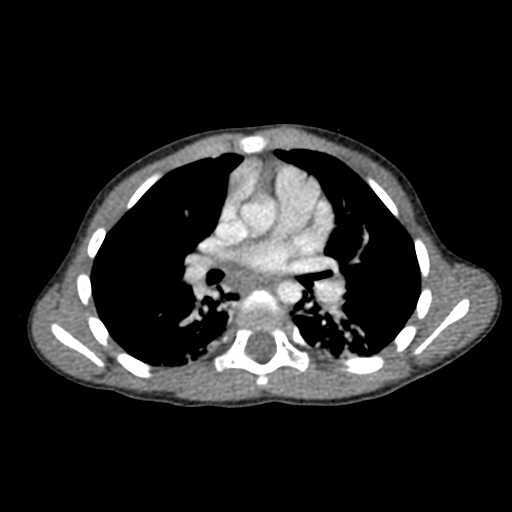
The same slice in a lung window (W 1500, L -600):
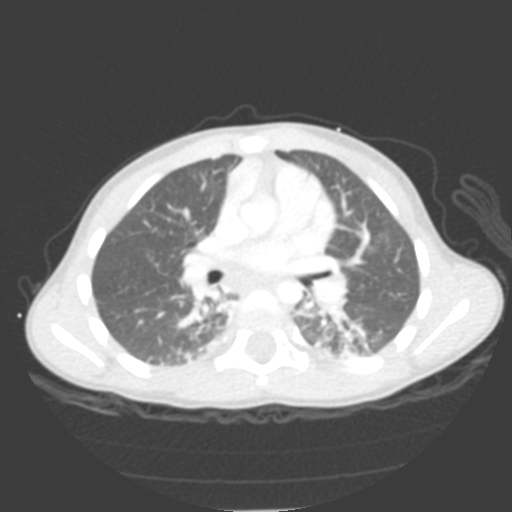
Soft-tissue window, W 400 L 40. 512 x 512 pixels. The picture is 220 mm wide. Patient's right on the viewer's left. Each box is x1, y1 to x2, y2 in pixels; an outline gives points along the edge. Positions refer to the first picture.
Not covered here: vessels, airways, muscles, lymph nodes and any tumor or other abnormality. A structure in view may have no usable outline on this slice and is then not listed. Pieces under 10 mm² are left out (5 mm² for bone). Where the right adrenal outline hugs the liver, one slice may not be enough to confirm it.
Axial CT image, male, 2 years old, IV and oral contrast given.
Structures:
- Right lung: outline [223, 154, 236, 154, 241, 160, 228, 174, 225, 196, 213, 230, 183, 258, 182, 281, 191, 290, 193, 308, 180, 325, 200, 321, 210, 310, 224, 313, 225, 323, 220, 334, 200, 347, 194, 356, 187, 354, 183, 363, 154, 365, 123, 348, 100, 318, 92, 294, 94, 260, 109, 231, 166, 174, 192, 162]; x1=207 y1=270 x2=222 y2=283
- Heart: outline [275, 166, 304, 172, 324, 193, 332, 225, 322, 250, 313, 263, 276, 273, 252, 272, 223, 263, 213, 253, 211, 239, 226, 204, 253, 175]
- Esophagus: x1=228 y1=271 x2=271 y2=289
- Spinal canal: x1=246 y1=331 x2=275 y2=360
- Left lung: outline [279, 150, 319, 152, 344, 164, 367, 185, 411, 239, 419, 271, 419, 294, 413, 310, 396, 335, 375, 352, 368, 346, 366, 333, 349, 319, 343, 308, 348, 289, 340, 268, 342, 263, 326, 253, 334, 230, 341, 227, 336, 221, 334, 206, 319, 180, 306, 169, 280, 158, 277, 155] with a hole [363, 224, 370, 239, 360, 256, 361, 261, 348, 266, 345, 263, 361, 243]; x1=295 y1=316 x2=324 y2=344; x1=326 y1=329 x2=341 y2=350; x1=354 y1=340 x2=363 y2=351
- Skeleton: outline [53, 324, 59, 326, 92, 352, 101, 361, 102, 365, 98, 365, 86, 355, 66, 345, 58, 339, 52, 330]; x1=77 y1=275 x2=90 y2=303; x1=87 y1=229 x2=105 y2=256; x1=89 y1=317 x2=107 y2=344; x1=118 y1=354 x2=149 y2=377; outline [154, 176, 157, 177, 156, 179, 139, 198, 131, 206, 128, 207, 128, 203, 135, 192, 148, 179]; outline [240, 330, 248, 330, 250, 332, 243, 352, 256, 363, 264, 365, 275, 355, 277, 346, 273, 332, 279, 330, 285, 335, 287, 341, 295, 349, 306, 354, 308, 359, 307, 366, 304, 370, 300, 370, 290, 365, 281, 365, 274, 370, 263, 374, 267, 379, 263, 384, 257, 382, 260, 377, 259, 374, 241, 367, 223, 367, 219, 370, 216, 367, 216, 359, 225, 355, 230, 350, 236, 340, 237, 333]; x1=241 y1=137 x2=264 y2=151; x1=244 y1=290 x2=275 y2=309; x1=294 y1=330 x2=305 y2=345; x1=346 y1=357 x2=382 y2=373; outline [370, 180, 375, 182, 386, 193, 393, 202, 397, 213, 393, 213, 384, 203, 371, 186, 369, 182]; x1=395 y1=326 x2=415 y2=351; x1=415 y1=240 x2=429 y2=275; outline [464, 299, 468, 301, 467, 311, 460, 318, 448, 324, 420, 352, 416, 353, 415, 351, 435, 331, 452, 310]; x1=417 y1=290 x2=431 y2=318
- Outer skin contour: outline [270, 124, 303, 125, 335, 132, 364, 144, 392, 163, 412, 186, 442, 241, 485, 270, 497, 285, 500, 307, 489, 331, 469, 350, 443, 367, 385, 395, 342, 405, 173, 405, 85, 386, 63, 377, 46, 365, 30, 342, 29, 315, 38, 295, 64, 258, 88, 208, 105, 185, 133, 162, 181, 138, 212, 130]